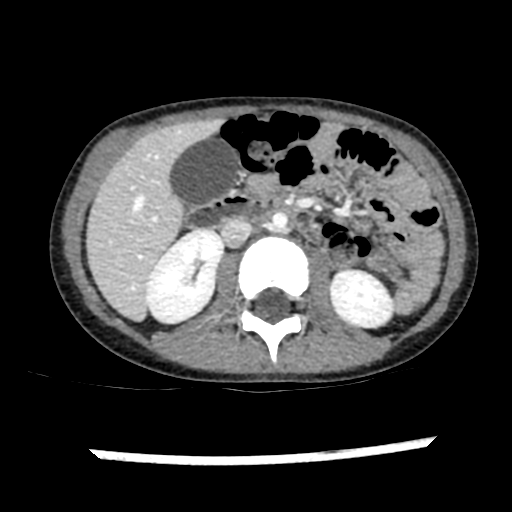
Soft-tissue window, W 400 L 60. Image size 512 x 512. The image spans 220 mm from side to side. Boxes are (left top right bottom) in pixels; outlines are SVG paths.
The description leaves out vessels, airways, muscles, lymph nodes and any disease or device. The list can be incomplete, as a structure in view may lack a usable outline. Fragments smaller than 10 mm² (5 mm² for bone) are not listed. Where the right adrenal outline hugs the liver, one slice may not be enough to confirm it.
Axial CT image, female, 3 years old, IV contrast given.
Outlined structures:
Liver: outline M213 119L223 121L210 134L183 147L171 161L167 186L183 208L179 228L146 278L143 318L138 321L131 319L109 303L94 280L88 262L87 229L96 195L113 166L145 135L173 125Z. The right kidney is at outline M197 230H211L223 242V252L215 269L211 295L191 316L171 323L160 321L148 306V278L159 259L177 241Z. The gallbladder is at outline M205 138L220 140L230 147L236 159V175L230 187L222 195L203 203L189 205L173 195L169 186V171L173 161L184 148Z. The duodenum is at outline M230 194H245L254 198L276 196L293 209V214L288 215L282 211H276L260 220L232 218L211 228H194L185 224L184 219L188 212Z. Large intestine at outline M274 110L315 116L321 123L319 130L312 139L294 143L283 149L270 169L257 173L248 172L240 166L234 150L218 131L232 116L250 112L263 115Z; (319 221 373 269). The small intestine is at outline M325 122L367 128L381 134L418 172L440 207L438 228L444 238V248L439 280L430 298L406 315L395 311V284L366 264L378 248L388 245L389 238L371 217L356 187L363 171L361 168L337 167L328 181L304 193L276 191L256 196L246 190L249 176L269 173L287 148L314 139Z; (293 209 319 245). The spinal canal is at (254 291 290 321). Left kidney at outline M345 270L367 273L382 284L391 302V315L386 322L377 326L365 327L350 323L336 312L330 297V286L334 276Z. Bones: outline M265 238H280L291 242L306 257L308 283L297 297L291 296L279 287L269 286L248 299L240 289L242 260L252 244Z; outline M245 310L272 325L285 318H290L295 315L299 317L301 328L297 332L287 333L279 341L277 345L276 360L274 362L270 356L268 346L262 337L257 332L253 330H245L242 327V321L240 318Z. The skin surface is at outline M211 97L315 98L347 102L403 120L437 146L458 175L471 205L477 232V268L465 305L436 341L409 361L380 375L362 379L325 383H214L177 379L136 365L104 347L80 325L57 288L49 253L52 215L74 162L96 134L119 118L163 104Z.